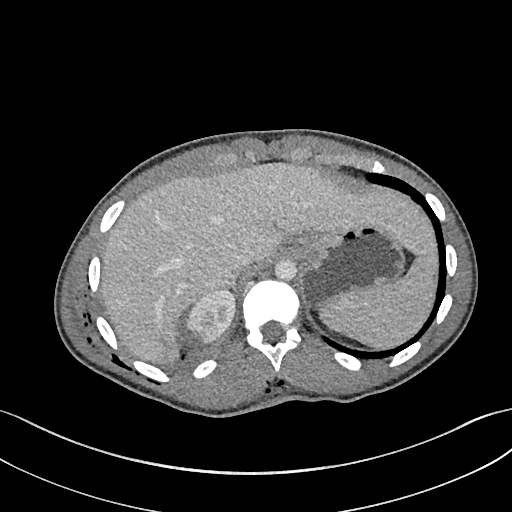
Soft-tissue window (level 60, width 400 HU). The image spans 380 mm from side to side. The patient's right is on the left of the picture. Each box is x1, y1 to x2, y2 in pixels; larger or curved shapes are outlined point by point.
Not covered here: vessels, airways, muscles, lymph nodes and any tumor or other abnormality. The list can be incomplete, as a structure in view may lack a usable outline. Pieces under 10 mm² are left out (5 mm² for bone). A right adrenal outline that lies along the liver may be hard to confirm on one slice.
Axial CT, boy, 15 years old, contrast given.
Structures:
- Liver: outline [271, 163, 313, 167, 354, 191, 374, 185, 407, 196, 429, 221, 435, 238, 438, 269, 425, 257, 408, 249, 380, 221, 353, 220, 320, 231, 292, 233, 231, 282, 200, 294, 190, 304, 182, 320, 183, 349, 174, 364, 156, 364, 133, 353, 108, 315, 101, 287, 108, 239, 120, 216, 138, 196, 169, 180]
- Right kidney: outline [218, 289, 226, 289, 232, 293, 235, 300, 233, 319, 228, 327, 212, 341, 205, 345, 195, 345, 190, 341, 184, 330, 186, 316, 198, 299]
- Spinal canal: outline [268, 321, 276, 321, 281, 325, 283, 328, 283, 335, 280, 339, 274, 341, 269, 340, 264, 336, 262, 327]
- Esophagus: outline [306, 233, 314, 234, 315, 239, 303, 257, 299, 260, 295, 260, 286, 252, 284, 244, 289, 238]
- Stomach: outline [362, 222, 379, 224, 397, 240, 404, 256, 402, 275, 389, 283, 342, 295, 318, 306, 307, 305, 301, 291, 302, 264, 306, 254, 320, 234, 346, 224]
- Spleen: outline [419, 257, 436, 274, 435, 294, 426, 320, 401, 343, 388, 347, 373, 346, 338, 331, 322, 319, 322, 309, 335, 302, 378, 292, 397, 283]
- Left lung: x1=348 y1=351 x2=392 y2=356; outline [371, 174, 381, 174, 384, 176, 390, 176, 392, 178, 401, 180, 409, 185, 422, 196, 438, 222, 442, 239, 442, 246, 444, 250, 445, 285, 441, 300, 435, 308, 438, 284, 440, 280, 441, 254, 439, 250, 439, 242, 436, 236, 436, 230, 432, 220, 426, 212, 426, 210, 410, 195, 388, 185, 382, 185, 380, 183, 375, 183, 371, 181, 368, 177]
- Skeleton: outline [95, 257, 99, 260, 100, 277, 97, 287, 93, 291, 89, 283, 88, 269, 91, 261]; outline [99, 317, 103, 318, 107, 322, 114, 333, 116, 340, 115, 348, 113, 348, 100, 333, 96, 323]; outline [119, 201, 122, 201, 124, 204, 119, 215, 108, 229, 102, 231, 100, 229, 100, 224, 104, 214, 112, 205]; outline [136, 361, 142, 361, 144, 363, 158, 368, 168, 378, 168, 380, 160, 381, 141, 373, 134, 366, 134, 362]; outline [207, 360, 213, 360, 216, 364, 215, 367, 207, 375, 201, 378, 196, 377, 194, 375, 195, 369]; outline [265, 280, 287, 284, 294, 291, 299, 302, 296, 314, 289, 323, 284, 324, 270, 319, 259, 327, 262, 335, 261, 342, 272, 347, 286, 341, 286, 332, 289, 329, 294, 328, 300, 337, 300, 340, 295, 343, 296, 346, 282, 356, 277, 370, 265, 354, 248, 342, 247, 336, 250, 331, 246, 327, 243, 312, 243, 301, 248, 292, 256, 284]; outline [338, 352, 354, 357, 360, 363, 359, 368, 356, 370, 351, 370, 343, 366, 334, 356]; x1=372 y1=161 x2=383 y2=172; outline [416, 342, 419, 342, 420, 347, 410, 358, 400, 364, 394, 366, 390, 365, 396, 354]; outline [428, 193, 435, 196, 442, 205, 445, 214, 445, 217, 442, 220, 437, 216, 428, 203, 426, 199, 426, 194]; outline [447, 295, 449, 295, 452, 299, 451, 305, 444, 318, 438, 323, 438, 310, 443, 299]; outline [448, 245, 450, 245, 456, 253, 456, 268, 452, 275, 448, 273, 446, 266, 446, 247]
- Outer skin contour: outline [292, 128, 333, 132, 391, 150, 423, 170, 450, 199, 467, 229, 477, 266, 473, 308, 452, 345, 408, 380, 353, 401, 325, 404, 292, 400, 226, 417, 176, 409, 136, 393, 79, 361, 66, 347, 58, 331, 54, 295, 64, 258, 83, 223, 104, 195, 140, 163, 174, 146, 218, 134]